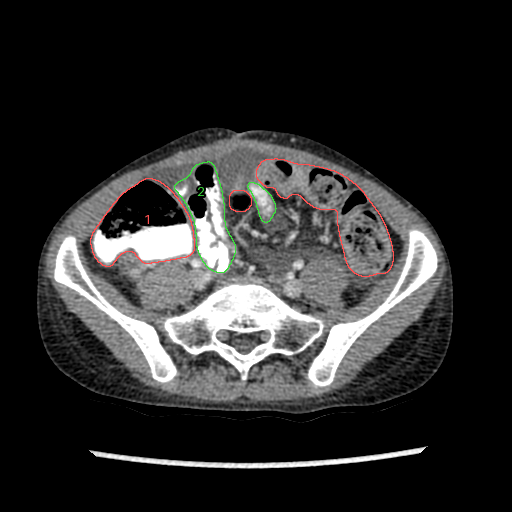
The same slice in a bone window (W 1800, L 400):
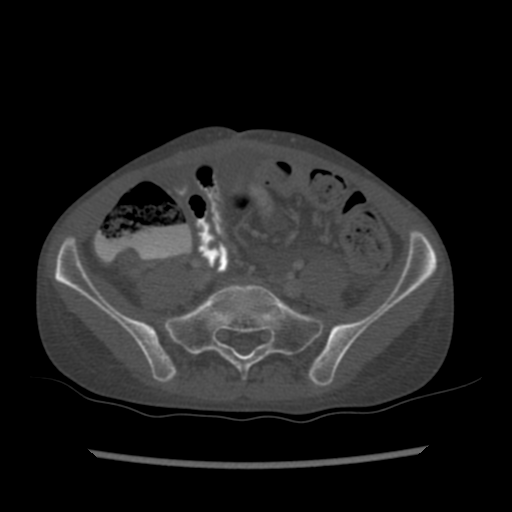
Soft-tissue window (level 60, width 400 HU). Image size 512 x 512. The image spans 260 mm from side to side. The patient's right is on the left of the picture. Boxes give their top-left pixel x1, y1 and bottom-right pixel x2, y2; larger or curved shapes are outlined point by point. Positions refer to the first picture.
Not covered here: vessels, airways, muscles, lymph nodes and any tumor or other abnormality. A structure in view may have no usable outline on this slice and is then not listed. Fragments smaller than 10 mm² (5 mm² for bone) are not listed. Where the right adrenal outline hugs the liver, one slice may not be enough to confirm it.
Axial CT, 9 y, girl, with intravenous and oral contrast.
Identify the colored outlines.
1: large intestine
2: small intestine
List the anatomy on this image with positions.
Small intestine: outline [207, 161, 215, 167, 222, 191, 225, 226, 235, 244, 233, 259, 224, 272, 213, 271, 202, 261, 196, 246, 194, 221, 186, 204, 174, 189, 174, 185, 185, 178, 196, 164]; outline [249, 182, 259, 184, 271, 195, 275, 203, 275, 212, 270, 220, 267, 222, 262, 221, 259, 216, 254, 198, 247, 187]
Large intestine: outline [145, 178, 160, 181, 178, 198, 191, 221, 194, 250, 186, 257, 151, 263, 144, 263, 133, 252, 126, 251, 112, 265, 102, 265, 92, 252, 92, 232, 117, 198]; x1=229 y1=190 x2=251 y2=211; outline [274, 158, 334, 170, 355, 183, 386, 226, 393, 251, 390, 269, 369, 276, 354, 273, 344, 257, 334, 209, 313, 207, 297, 194, 280, 197, 274, 188, 266, 187, 257, 179, 256, 169, 260, 162]
Bones: outline [70, 236, 75, 239, 77, 255, 83, 269, 100, 295, 122, 314, 142, 321, 155, 330, 159, 344, 176, 370, 171, 379, 164, 382, 155, 379, 134, 338, 93, 302, 54, 278, 58, 251, 63, 241]; outline [233, 284, 254, 284, 269, 290, 284, 305, 319, 320, 323, 325, 321, 333, 293, 357, 280, 352, 269, 353, 249, 367, 245, 379, 242, 378, 245, 372, 217, 351, 210, 349, 193, 354, 170, 337, 164, 327, 167, 319, 186, 314, 216, 291] with a hole [221, 328, 240, 332, 268, 329, 271, 337, 265, 344, 242, 355, 216, 339, 215, 333]; outline [413, 230, 421, 232, 432, 245, 437, 258, 434, 272, 417, 288, 374, 320, 354, 340, 339, 362, 330, 383, 323, 386, 316, 385, 308, 377, 308, 373, 314, 360, 324, 348, 330, 330, 335, 325, 363, 319, 386, 300, 398, 282, 406, 263, 409, 233]
Skin surface: outline [205, 128, 273, 130, 310, 138, 369, 171, 425, 216, 445, 249, 453, 293, 452, 327, 447, 350, 439, 367, 425, 384, 411, 393, 371, 406, 305, 414, 211, 411, 149, 406, 100, 395, 82, 387, 55, 365, 42, 342, 37, 318, 38, 265, 52, 228, 72, 204, 114, 172, 175, 138]